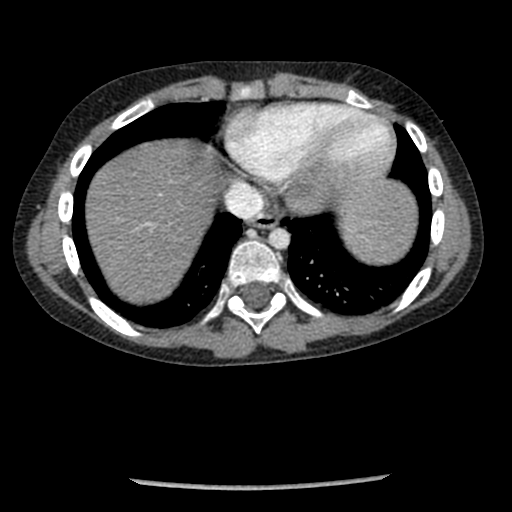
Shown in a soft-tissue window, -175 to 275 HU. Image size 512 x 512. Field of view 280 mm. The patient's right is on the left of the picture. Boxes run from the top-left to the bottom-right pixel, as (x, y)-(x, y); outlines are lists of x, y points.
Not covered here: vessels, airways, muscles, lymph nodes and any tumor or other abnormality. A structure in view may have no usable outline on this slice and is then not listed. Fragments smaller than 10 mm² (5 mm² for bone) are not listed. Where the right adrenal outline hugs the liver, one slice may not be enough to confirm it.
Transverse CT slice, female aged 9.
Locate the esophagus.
At (246, 214)-(278, 228).
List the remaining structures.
Right lung: outline (205, 102) (220, 102) (223, 108) (202, 133) (165, 135) (138, 141) (106, 159) (91, 175) (83, 197) (83, 227) (89, 252) (112, 300) (105, 301) (84, 271) (72, 230) (74, 194) (84, 167) (115, 132) (146, 114) (169, 104); outline (225, 213) (239, 221) (241, 232) (231, 244) (225, 270) (215, 292) (202, 307) (187, 320) (163, 327) (142, 323) (124, 311) (123, 306) (133, 309) (135, 313) (143, 308) (158, 306) (176, 295) (218, 216)
Liver: outline (167, 139) (188, 139) (211, 146) (219, 159) (226, 184) (217, 194) (205, 233) (174, 289) (156, 301) (132, 303) (113, 291) (93, 251) (86, 223) (88, 191) (97, 172) (116, 156) (136, 146); outline (383, 179) (400, 182) (410, 190) (417, 207) (417, 224) (406, 252) (395, 261) (376, 265) (360, 260) (347, 248) (339, 232) (336, 211) (339, 206)
Heart: outline (294, 101) (338, 103) (385, 119) (395, 135) (395, 152) (388, 168) (349, 198) (316, 213) (281, 213) (254, 200) (233, 181) (224, 165) (219, 148) (222, 125) (233, 112) (248, 106)
Spinal canal: (243, 283)-(268, 306)
Left lung: outline (396, 126) (407, 133) (425, 169) (431, 211) (427, 250) (421, 264) (392, 299) (379, 302) (368, 293) (371, 305) (366, 311) (339, 311) (325, 299) (312, 297) (309, 289) (299, 287) (292, 278) (288, 260) (294, 233) (286, 222) (323, 220) (339, 247) (364, 268) (381, 270) (403, 262) (416, 249) (420, 202) (410, 184) (392, 172) (398, 151) with a hole (340, 279) (350, 288) (349, 292) (341, 289) with a hole (333, 287) (337, 287) (348, 301) (346, 304) (334, 296)
Bones: (58, 192)-(72, 222); outline (65, 236) (71, 239) (75, 247) (79, 264) (76, 273) (74, 273) (70, 269) (63, 252) (62, 241); outline (87, 145) (91, 148) (90, 154) (79, 173) (73, 176) (70, 171) (71, 161) (76, 152) (83, 146); outline (91, 298) (94, 298) (101, 302) (123, 319) (134, 331) (139, 334) (127, 335) (107, 324) (93, 309) (90, 302); outline (148, 100) (152, 103) (152, 107) (124, 125) (117, 128) (112, 127) (114, 121) (121, 114) (141, 102) (146, 102); outline (222, 284) (226, 284) (229, 287) (229, 297) (231, 298) (233, 296) (237, 296) (242, 301) (243, 308) (250, 313) (259, 314) (267, 311) (271, 307) (272, 298) (277, 293) (281, 293) (284, 295) (285, 302) (261, 326) (258, 333) (247, 321) (235, 313) (227, 303) (223, 305) (221, 311) (217, 315) (211, 316) (205, 320) (217, 303); (230, 241)-(279, 284); outline (288, 281) (295, 289) (295, 292) (298, 296) (320, 313) (319, 316) (313, 315) (303, 310) (290, 297) (287, 296) (282, 288) (282, 285); (346, 90)-(370, 107); outline (426, 268) (429, 268) (430, 272) (425, 285) (405, 307) (395, 310) (400, 304) (402, 297) (411, 282) (418, 273); (406, 123)-(426, 151); (428, 168)-(443, 195); (431, 210)-(444, 244)
Skin surface: outline (212, 60) (353, 62) (381, 70) (418, 94) (435, 112) (457, 148) (479, 205) (483, 253) (475, 280) (463, 299) (432, 321) (352, 351) (279, 363) (217, 367) (167, 363) (126, 353) (99, 343) (50, 316) (22, 280) (14, 260) (12, 240) (24, 190) (62, 121) (83, 98) (111, 80) (150, 68)